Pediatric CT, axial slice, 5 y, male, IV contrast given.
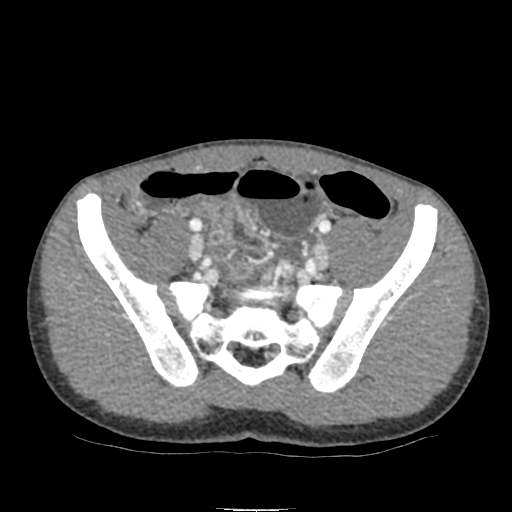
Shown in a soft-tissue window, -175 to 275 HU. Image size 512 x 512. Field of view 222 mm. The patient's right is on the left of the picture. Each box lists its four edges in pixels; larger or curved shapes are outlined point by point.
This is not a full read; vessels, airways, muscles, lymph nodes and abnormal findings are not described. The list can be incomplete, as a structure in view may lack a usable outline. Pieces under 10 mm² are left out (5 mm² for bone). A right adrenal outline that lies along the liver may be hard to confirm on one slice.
On this slice:
The large bowel is at outline (164, 167) (173, 167) (186, 172) (234, 169) (238, 170) (240, 175) (231, 198) (212, 213) (196, 215) (186, 206) (150, 205) (147, 208) (148, 224) (144, 227) (136, 225) (126, 209) (126, 193) (147, 173); outline (339, 169) (352, 169) (364, 174) (390, 196) (393, 201) (393, 210) (387, 220) (379, 224) (374, 223) (360, 215) (334, 207) (323, 197) (318, 188) (317, 178) (325, 172). Small bowel at outline (261, 167) (275, 169) (293, 178) (311, 179) (322, 200) (322, 210) (307, 235) (286, 238) (269, 230) (256, 209) (245, 205) (243, 209) (251, 229) (268, 241) (268, 250) (262, 259) (249, 255) (244, 257) (252, 265) (275, 259) (257, 282) (229, 285) (222, 281) (214, 259) (204, 252) (203, 220) (232, 201) (245, 170). Bone: outline (89, 193) (95, 194) (101, 201) (101, 216) (107, 236) (123, 264) (135, 277) (157, 287) (156, 293) (173, 327) (195, 362) (198, 372) (191, 384) (176, 386) (156, 370) (123, 306) (85, 252) (78, 231) (77, 201); outline (183, 283) (205, 288) (201, 311) (217, 320) (225, 319) (236, 309) (246, 306) (273, 310) (288, 325) (294, 325) (301, 318) (309, 318) (296, 302) (296, 294) (304, 284) (338, 286) (342, 294) (329, 322) (318, 327) (310, 321) (319, 340) (307, 359) (290, 363) (281, 374) (250, 385) (199, 355) (190, 336) (192, 323) (179, 310) (176, 300) (181, 298) (172, 289) (173, 284) with a hole (230, 340) (253, 347) (276, 342) (281, 351) (260, 368) (242, 366) (225, 348); left=241, top=285, right=282, bottom=299; outline (418, 204) (427, 204) (437, 210) (435, 240) (428, 260) (374, 332) (354, 375) (334, 391) (317, 390) (308, 376) (341, 323) (352, 301) (353, 291) (371, 287) (392, 268) (411, 235). Body surface (skin): outline (238, 138) (291, 140) (335, 150) (425, 184) (455, 212) (483, 269) (489, 299) (489, 327) (481, 359) (469, 384) (456, 403) (434, 423) (406, 437) (348, 448) (301, 448) (249, 441) (169, 445) (112, 433) (80, 416) (52, 391) (32, 350) (26, 298) (38, 243) (60, 201) (78, 182) (97, 172) (192, 144).